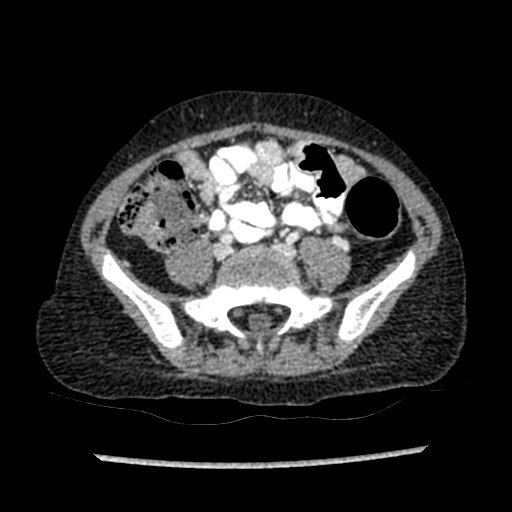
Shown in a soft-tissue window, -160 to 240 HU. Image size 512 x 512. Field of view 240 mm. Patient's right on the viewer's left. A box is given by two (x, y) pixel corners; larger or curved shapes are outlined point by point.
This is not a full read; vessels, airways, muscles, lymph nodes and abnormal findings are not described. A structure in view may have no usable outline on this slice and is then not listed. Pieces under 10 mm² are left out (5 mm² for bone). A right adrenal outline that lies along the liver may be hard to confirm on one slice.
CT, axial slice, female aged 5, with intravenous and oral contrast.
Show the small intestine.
Outline (253, 140) (309, 142) (349, 156) (368, 170) (345, 190) (339, 213) (331, 226) (309, 231) (285, 225) (259, 241) (244, 241) (229, 233) (210, 230) (211, 209) (179, 154) (187, 149) (202, 160) (223, 146); about 28.9 cm² on this slice.
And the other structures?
- Large intestine: outline (167, 158) (177, 159) (185, 168) (207, 221) (197, 235) (170, 251) (161, 252) (150, 248) (139, 235) (123, 231) (116, 213) (135, 185); outline (365, 176) (374, 176) (386, 183) (394, 190) (401, 202) (399, 222) (391, 236) (385, 240) (373, 240) (359, 235) (350, 227) (344, 214) (343, 199) (348, 188) (355, 181); about 18.8 cm² on this slice
- Skeleton: outline (107, 255) (111, 256) (122, 272) (141, 290) (168, 308) (181, 337) (177, 345) (169, 347) (159, 341) (138, 305) (104, 276) (104, 257); outline (223, 285) (234, 289) (243, 286) (272, 287) (276, 291) (293, 286) (309, 300) (327, 298) (331, 305) (319, 317) (315, 317) (300, 327) (291, 325) (281, 333) (280, 331) (291, 313) (291, 309) (287, 305) (269, 302) (263, 297) (250, 303) (236, 305) (226, 312) (226, 316) (242, 334) (238, 336) (226, 328) (219, 329) (218, 326) (206, 325) (186, 311) (186, 303) (205, 299) (216, 288); outline (410, 252) (414, 257) (411, 275) (388, 292) (377, 305) (359, 334) (350, 340) (342, 338) (339, 335) (339, 331) (346, 308) (350, 302) (383, 281) (398, 267)
- Outer skin contour: outline (223, 90) (294, 92) (328, 100) (384, 133) (424, 173) (447, 208) (466, 274) (465, 339) (457, 359) (443, 376) (418, 387) (335, 398) (301, 407) (264, 407) (219, 399) (101, 399) (64, 386) (50, 373) (38, 350) (36, 321) (54, 282) (66, 237) (84, 195) (114, 154) (149, 120) (179, 102)